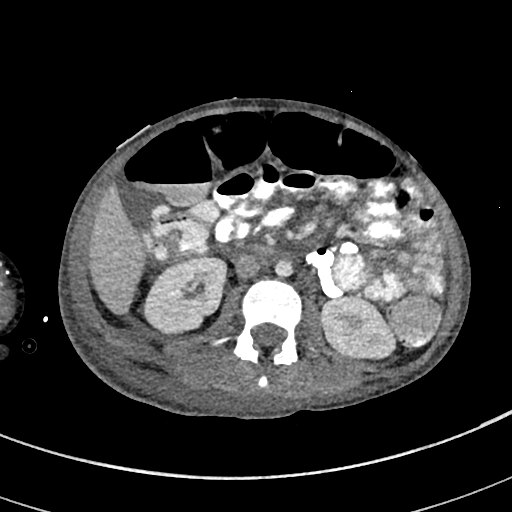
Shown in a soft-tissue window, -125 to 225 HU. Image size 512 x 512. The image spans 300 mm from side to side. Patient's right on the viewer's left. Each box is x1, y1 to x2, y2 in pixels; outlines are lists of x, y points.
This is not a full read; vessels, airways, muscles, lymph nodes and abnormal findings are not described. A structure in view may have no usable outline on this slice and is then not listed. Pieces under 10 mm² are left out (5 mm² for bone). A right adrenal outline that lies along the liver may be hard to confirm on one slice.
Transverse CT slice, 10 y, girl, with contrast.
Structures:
| Structure | Location |
|---|---|
| Liver | outline [113, 181, 117, 184, 123, 207, 141, 237, 145, 251, 143, 269, 129, 309, 122, 314, 115, 314, 107, 307, 90, 274, 94, 222, 100, 204]; about 16.9 cm² on this slice |
| Large intestine | outline [242, 110, 260, 113, 268, 127, 280, 110, 307, 112, 344, 124, 388, 146, 399, 158, 400, 172, 395, 177, 357, 180, 292, 170, 280, 163, 267, 145, 259, 159, 210, 189, 208, 197, 220, 213, 211, 234, 210, 253, 150, 265, 142, 230, 157, 197, 128, 181, 123, 172, 125, 163, 138, 148, 169, 126, 205, 115]; x1=387 y1=293 x2=441 y2=347; about 74.7 cm² on this slice |
| Right kidney | outline [202, 256, 220, 258, 226, 264, 219, 305, 195, 329, 167, 333, 154, 328, 147, 321, 143, 311, 152, 285, 170, 266]; about 16.4 cm² on this slice |
| Small intestine | outline [267, 152, 286, 170, 324, 178, 366, 182, 412, 176, 430, 200, 441, 228, 447, 264, 444, 301, 416, 290, 409, 290, 387, 305, 350, 294, 327, 297, 322, 291, 317, 269, 306, 262, 305, 256, 319, 246, 336, 246, 356, 235, 356, 227, 346, 211, 327, 201, 316, 199, 299, 203, 293, 219, 280, 230, 226, 243, 216, 241, 214, 232, 222, 212, 210, 196, 212, 190, 240, 170, 258, 162]; about 66.3 cm² on this slice |
| Duodenum | x1=247 y1=242 x2=275 y2=256 |
| Left kidney | outline [342, 296, 363, 299, 380, 313, 392, 330, 396, 341, 395, 349, 389, 356, 380, 359, 351, 357, 338, 352, 330, 345, 324, 334, 321, 314, 328, 301]; about 12.5 cm² on this slice |
| Skeleton | x1=215 y1=336 x2=231 y2=343; outline [262, 281, 275, 281, 290, 286, 300, 301, 299, 319, 293, 330, 297, 358, 289, 364, 274, 362, 274, 357, 282, 351, 282, 344, 287, 338, 288, 332, 285, 328, 271, 321, 263, 321, 252, 326, 249, 330, 253, 341, 251, 346, 257, 352, 257, 361, 242, 359, 234, 352, 238, 337, 245, 326, 244, 298, 252, 286]; x1=259 y1=377 x2=266 y2=385 |
| Outer skin contour | x1=1 y1=254 x2=24 y2=361; outline [255, 98, 286, 100, 341, 112, 366, 124, 388, 142, 416, 158, 443, 195, 463, 234, 471, 269, 469, 302, 459, 332, 439, 362, 416, 380, 381, 397, 340, 409, 304, 411, 270, 420, 176, 415, 118, 392, 99, 378, 75, 350, 62, 322, 58, 301, 58, 274, 64, 237, 82, 190, 98, 168, 126, 140, 145, 128, 199, 106, 220, 100] |